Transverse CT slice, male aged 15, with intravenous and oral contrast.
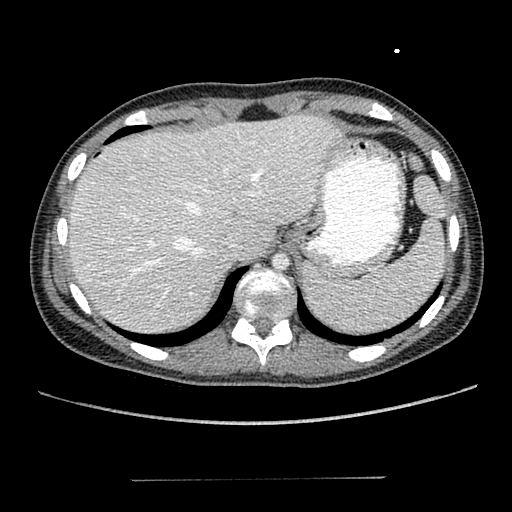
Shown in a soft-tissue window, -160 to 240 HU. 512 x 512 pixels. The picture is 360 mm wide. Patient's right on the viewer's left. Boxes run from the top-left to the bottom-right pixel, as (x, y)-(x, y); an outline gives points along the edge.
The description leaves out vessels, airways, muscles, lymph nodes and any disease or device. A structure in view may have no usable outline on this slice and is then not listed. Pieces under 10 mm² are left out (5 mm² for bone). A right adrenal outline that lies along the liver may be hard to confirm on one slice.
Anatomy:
| Organ or tissue | Where |
|---|---|
| Spinal canal | outline (257, 315) (267, 316) (273, 321) (273, 328) (265, 335) (259, 333) (254, 327) (253, 319) |
| Right lung | (114, 126)-(138, 137); outline (239, 269) (242, 269) (243, 272) (233, 288) (231, 303) (228, 309) (222, 319) (214, 327) (201, 335) (177, 345) (151, 345) (136, 341) (127, 336) (128, 333) (143, 334) (146, 336) (161, 336) (165, 334) (175, 334) (189, 329) (209, 313) (218, 300) (226, 280) (232, 273) |
| Left lung | outline (300, 300) (307, 311) (320, 324) (336, 334) (354, 337) (380, 334) (381, 339) (373, 343) (351, 344) (340, 343) (327, 337) (323, 337) (311, 331) (302, 321) (298, 312) (298, 303); outline (416, 314) (418, 314) (417, 318) (405, 328) (389, 335) (386, 334) (388, 331) (403, 324) |
| Liver | outline (302, 114) (323, 118) (343, 133) (328, 146) (323, 156) (311, 211) (279, 224) (275, 228) (273, 243) (263, 257) (229, 266) (215, 287) (205, 313) (198, 320) (176, 331) (141, 333) (110, 323) (91, 305) (78, 286) (71, 266) (68, 210) (80, 176) (99, 151) (119, 140) (145, 133) (187, 132) (226, 123) |
| Spleen | outline (410, 152) (420, 158) (423, 170) (435, 184) (447, 212) (446, 217) (440, 220) (444, 239) (444, 266) (440, 281) (428, 298) (396, 325) (368, 334) (341, 333) (321, 322) (309, 308) (301, 286) (302, 262) (309, 261) (336, 278) (358, 280) (407, 253) (428, 216) (420, 209) (414, 196) (417, 175) (410, 167) |
| Stomach | outline (348, 136) (366, 136) (386, 145) (399, 160) (406, 178) (403, 222) (391, 255) (382, 264) (356, 277) (335, 275) (294, 245) (281, 245) (279, 242) (279, 237) (294, 223) (313, 213) (325, 157) (336, 142) |
| Bones | outline (61, 219) (65, 221) (67, 228) (67, 234) (64, 243) (61, 243) (58, 238) (58, 222); outline (80, 154) (83, 154) (85, 156) (85, 162) (80, 172) (74, 178) (71, 179) (68, 176) (68, 169) (73, 160); outline (72, 284) (78, 288) (85, 298) (89, 307) (88, 312) (86, 312) (74, 298) (70, 288); (126, 112)-(146, 124); outline (133, 344) (142, 344) (150, 346) (164, 352) (166, 355) (162, 359) (151, 359) (137, 352) (132, 347); outline (241, 319) (246, 320) (253, 327) (254, 334) (261, 339) (265, 339) (268, 337) (272, 333) (273, 328) (276, 324) (282, 320) (285, 320) (288, 324) (291, 333) (291, 339) (287, 343) (272, 346) (266, 354) (265, 361) (262, 363) (257, 352) (251, 346) (236, 340) (232, 336) (232, 331) (238, 321); outline (260, 271) (272, 272) (276, 275) (281, 276) (285, 280) (285, 282) (284, 283) (281, 281) (277, 281) (275, 283) (274, 289) (263, 289) (259, 291) (255, 291) (253, 289) (254, 281) (252, 279) (244, 283) (242, 282) (250, 273); outline (369, 346) (381, 346) (384, 350) (380, 355) (368, 361) (358, 361) (350, 356) (350, 353) (353, 350); outline (374, 104) (378, 104) (388, 111) (391, 117) (389, 119) (383, 119) (371, 115) (370, 112); outline (440, 297) (443, 298) (443, 302) (440, 308) (426, 324) (422, 325) (422, 317) (431, 305); outline (433, 151) (437, 151) (445, 160) (449, 168) (448, 179) (444, 179) (436, 169) (432, 159); outline (452, 217) (456, 219) (459, 227) (459, 236) (455, 248) (452, 248) (450, 244) (449, 235) (450, 219) |
| Skin surface | outline (297, 78) (340, 78) (377, 88) (424, 118) (455, 152) (475, 198) (483, 238) (481, 292) (464, 329) (440, 348) (386, 373) (328, 387) (188, 385) (109, 367) (62, 344) (44, 323) (34, 300) (30, 244) (42, 196) (69, 146) (109, 112) (148, 92) (193, 82) (257, 84) |